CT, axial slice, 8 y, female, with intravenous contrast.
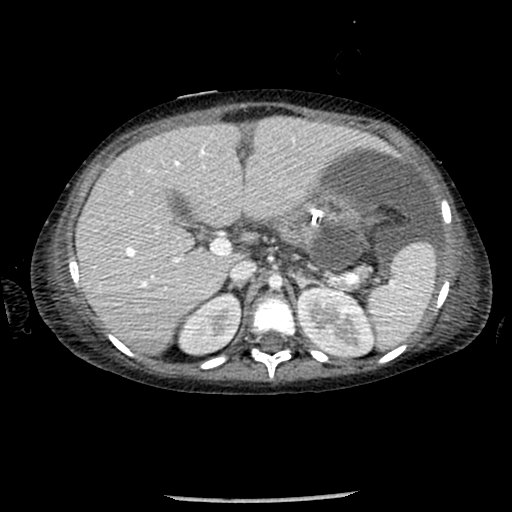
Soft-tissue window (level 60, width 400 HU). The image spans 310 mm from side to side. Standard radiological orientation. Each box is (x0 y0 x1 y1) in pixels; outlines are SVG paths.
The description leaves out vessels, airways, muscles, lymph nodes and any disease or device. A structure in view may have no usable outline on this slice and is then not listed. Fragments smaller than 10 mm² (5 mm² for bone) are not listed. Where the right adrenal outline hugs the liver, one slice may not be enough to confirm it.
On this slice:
Liver: outline M278 116L354 130L378 139L389 149L357 148L342 153L324 169L298 203L269 217L241 216L224 225H213L201 218L187 199L180 195L173 197L170 208L174 223L191 237L197 248L214 256L239 257L229 266L219 287L179 320L164 347L149 354L133 350L101 319L80 280L76 230L98 179L118 157L138 144L167 132L206 125L238 128L235 151L244 178L256 147L257 125Z
Gallbladder: (172 198 198 231)
Right kidney: outline M224 294L233 295L240 305L239 323L231 338L223 346L213 351L194 354L184 350L179 343V335L186 320L201 305Z
Right adrenal: (224 279 245 293)
Vertebral canal: (258 331 283 352)
Stomach: outline M322 190L340 192L348 198L359 211V225L348 226L337 221H327L317 228L304 245L281 238L274 220L304 203L315 191Z
Left adrenal: outline M291 270L299 275L315 280L321 284L307 283L300 287L296 276Z
Left kidney: outline M315 287L339 290L357 302L373 332L374 342L368 352L358 356L335 355L320 349L307 337L298 320L297 303L305 289Z
Spleen: outline M417 241L429 242L433 248L435 278L431 296L412 332L394 347L381 349L377 345L376 333L367 307L370 293L374 288L390 281L392 260L396 253Z
Bone: (70 261 79 283); outline M109 335H112L121 342L131 352L132 355H128L120 350L112 342Z; (201 357 224 368); outline M253 349H256L269 356H272L279 351L288 350L290 357L286 360L280 361L275 366L272 377H270L267 366L263 362L255 359L253 356Z; (254 298 293 334); (311 350 327 361); (380 345 405 362); (437 282 448 307); (441 201 450 223)
Body surface (skin): outline M257 88L317 92L367 104L399 121L434 154L455 184L473 219L491 270L489 318L469 343L413 369L354 387L313 393L218 395L154 387L97 367L73 353L37 317H32L20 328L13 326L1 296V286L6 283L22 284L27 280L36 240L53 206L79 166L110 134L145 110L179 96Z